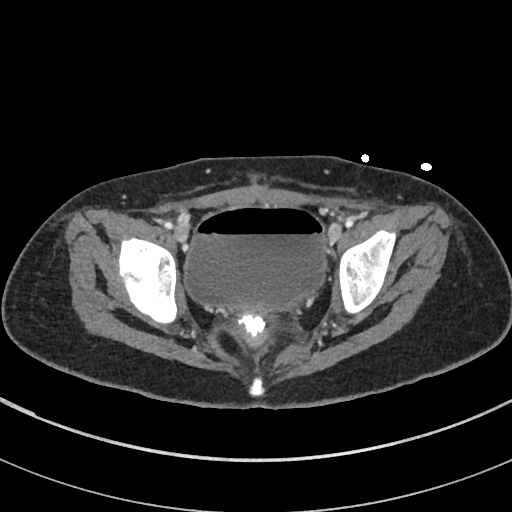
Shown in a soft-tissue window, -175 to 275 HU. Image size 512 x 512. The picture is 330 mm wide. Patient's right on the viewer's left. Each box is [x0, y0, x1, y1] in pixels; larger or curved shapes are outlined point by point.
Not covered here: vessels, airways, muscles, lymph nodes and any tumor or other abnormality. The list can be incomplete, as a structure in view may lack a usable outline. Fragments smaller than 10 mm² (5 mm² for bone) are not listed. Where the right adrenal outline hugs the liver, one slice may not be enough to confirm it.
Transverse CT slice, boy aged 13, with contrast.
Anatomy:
Urinary bladder: outline 244,205 302,208 322,222 325,229 325,277 322,284 301,301 278,309 228,308 199,303 188,293 184,265 197,224 212,212; 54.0 cm²
Rectum: [236, 311, 277, 347]; 4.9 cm²
Bones: outline 132,238 151,242 165,249 173,258 176,276 174,287 176,312 175,317 169,322 156,321 140,311 130,300 124,278 119,272 119,258 122,242; [251, 379, 262, 394]; outline 380,230 395,235 383,282 374,298 365,307 357,312 350,312 344,305 340,287 339,268 342,256 347,250 369,239
Skin surface: outline 300,155 338,157 367,167 406,172 433,183 457,200 484,228 510,266 510,333 488,352 464,365 383,393 322,407 210,409 157,401 73,377 26,354 1,327 1,289 19,254 44,222 76,194 106,180 200,158